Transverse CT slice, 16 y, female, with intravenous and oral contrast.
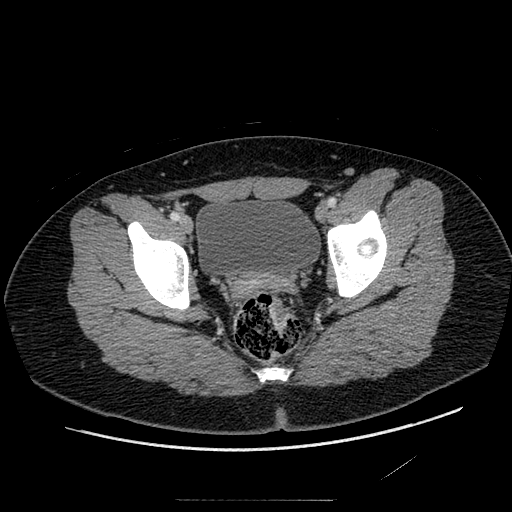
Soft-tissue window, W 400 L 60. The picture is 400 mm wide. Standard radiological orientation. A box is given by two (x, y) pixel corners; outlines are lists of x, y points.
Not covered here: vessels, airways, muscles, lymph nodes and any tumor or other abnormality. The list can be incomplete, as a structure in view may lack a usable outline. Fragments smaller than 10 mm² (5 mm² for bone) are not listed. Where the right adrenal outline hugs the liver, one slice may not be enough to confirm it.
Anatomy:
[{"structure": "urinary bladder", "location": ["outline (249, 200) (284, 201) (300, 209) (319, 236) (320, 250) (315, 261) (295, 270) (207, 272) (199, 258) (198, 212) (210, 204)"]},
{"structure": "rectum", "location": ["outline (258, 292) (277, 294) (302, 327) (301, 339) (296, 349) (278, 363) (259, 363) (244, 354) (234, 341) (233, 323) (236, 312) (245, 299)"]},
{"structure": "uterus and cervix", "location": ["(235, 272)-(279, 295)"]},
{"structure": "left femoral head", "location": ["(361, 245)-(371, 254)"]},
{"structure": "other bones", "location": ["outline (134, 221) (138, 222) (150, 237) (171, 241) (184, 250) (188, 261) (189, 303) (186, 308) (182, 310) (171, 308) (159, 302) (147, 290) (136, 273) (133, 248) (128, 234) (128, 226)", "(252, 366)-(292, 383)", "outline (370, 210) (376, 214) (386, 240) (386, 256) (383, 266) (374, 279) (360, 292) (351, 297) (342, 296) (338, 290) (329, 254) (327, 234) (336, 226) (359, 221) with a hole (365, 237) (374, 237) (380, 244) (379, 251) (370, 260) (363, 260) (355, 251) (358, 241)"]},
{"structure": "skin surface", "location": ["outline (245, 136) (303, 136) (365, 146) (427, 162) (463, 181) (487, 208) (511, 250) (509, 296) (485, 365) (476, 373) (408, 407) (369, 421) (311, 433) (275, 431) (255, 437) (208, 437) (144, 427) (94, 413) (38, 386) (24, 363) (4, 302) (12, 270) (37, 230) (69, 200) (110, 174) (199, 144)"]}]